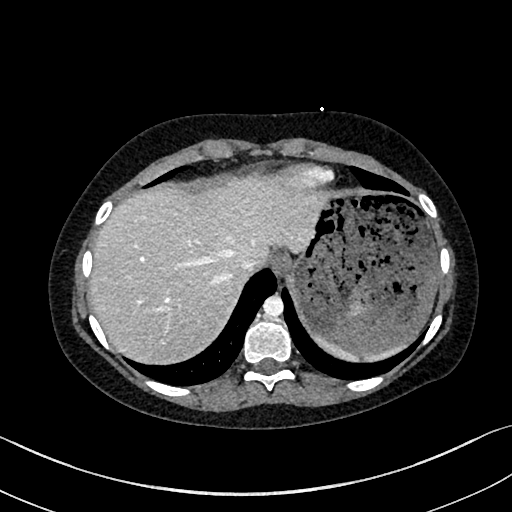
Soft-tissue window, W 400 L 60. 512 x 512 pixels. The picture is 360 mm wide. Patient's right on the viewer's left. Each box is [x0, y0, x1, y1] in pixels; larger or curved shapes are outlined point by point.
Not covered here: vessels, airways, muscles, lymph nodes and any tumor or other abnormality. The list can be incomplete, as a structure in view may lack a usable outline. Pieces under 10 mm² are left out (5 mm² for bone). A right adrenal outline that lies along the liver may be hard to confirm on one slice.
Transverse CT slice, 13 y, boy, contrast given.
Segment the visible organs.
The liver is at outline 248,173 258,174 282,191 317,190 321,194 306,244 298,253 279,244 269,248 262,266 245,280 217,335 196,355 172,363 146,363 126,357 106,335 90,295 94,255 115,206 124,198 150,188 163,187 192,193. Right lung at outline 264,268 268,268 276,277 277,288 265,299 247,329 235,362 221,376 201,384 175,386 151,379 130,365 129,360 143,364 173,364 198,354 223,329 245,283; outline 181,167 188,169 190,172 172,179 156,182 158,178 167,172. Spinal canal: [257, 358, 278, 374]. The heart is at [266, 162, 334, 190]. The esophagus is at [271, 252, 285, 273]. Left lung at outline 285,290 289,295 295,315 305,333 321,351 336,360 348,364 374,364 387,360 410,347 412,349 407,356 382,373 354,379 345,379 330,375 315,367 296,346 284,317 284,300 282,296; outline 355,168 364,170 366,172 369,172 376,176 380,176 382,178 386,178 399,185 403,189 403,191 400,192 392,189 373,189 370,187 365,187 354,174 353,169. Stomach: outline 346,191 388,192 414,200 429,223 440,266 433,305 419,332 404,343 366,355 344,349 311,327 291,289 293,268 308,244 321,205 329,196. Spleen: outline 314,333 342,350 361,357 372,356 404,344 406,344 406,346 396,353 383,359 367,362 354,362 336,357 326,352 313,339 312,334. Skeleton: [82, 252, 92, 276]; outline 90,316 93,316 98,322 105,336 107,347 105,347 100,342 94,333 90,325; [96, 202, 111, 223]; outline 150,381 175,388 182,388 187,390 188,392 184,395 177,396 166,395 150,387 147,384 147,382; outline 282,370 289,370 293,374 293,378 279,379 273,383 271,389 268,389 264,382 261,380 246,380 244,378 245,374 250,371 257,374 270,376; [245, 322, 289, 362]; [348, 378, 381, 391]; outline 420,195 426,196 431,201 435,209 435,216 430,215 422,207 419,198; outline 437,316 441,317 441,322 431,338 424,343 424,339 430,325; [440, 249, 449, 272]. Outer skin contour at outline 319,110 358,114 396,131 425,157 457,202 473,243 479,287 471,336 456,366 443,377 367,411 323,423 282,429 229,429 169,421 132,409 93,385 74,367 60,346 52,323 48,277 64,223 102,166 136,135 174,118 196,114 286,114.